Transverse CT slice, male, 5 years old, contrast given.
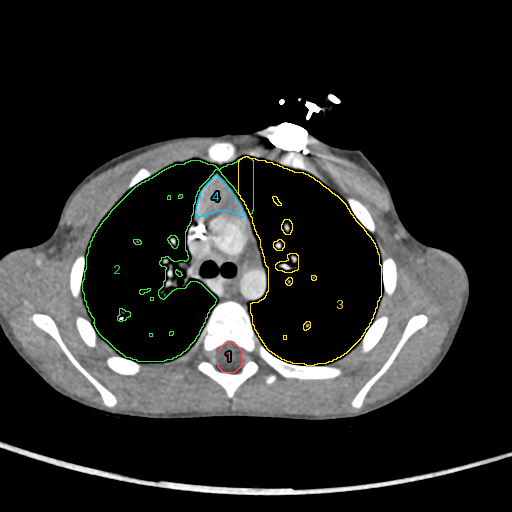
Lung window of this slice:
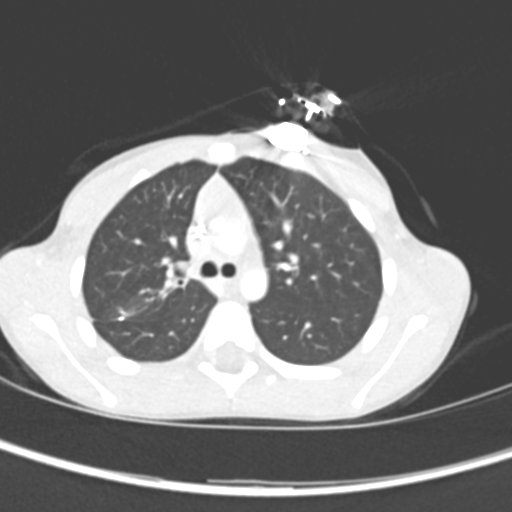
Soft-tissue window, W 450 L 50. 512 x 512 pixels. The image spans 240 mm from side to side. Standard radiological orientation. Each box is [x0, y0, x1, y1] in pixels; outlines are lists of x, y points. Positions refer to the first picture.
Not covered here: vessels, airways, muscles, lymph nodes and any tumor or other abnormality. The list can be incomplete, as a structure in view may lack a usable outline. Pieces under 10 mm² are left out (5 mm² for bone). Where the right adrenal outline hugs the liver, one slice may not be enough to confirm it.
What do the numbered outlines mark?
1: spinal canal
2: right lung
3: left lung
4: thymus
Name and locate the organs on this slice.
Right lung at outline 245,156 253,160 252,213 216,169 195,197 191,221 185,232 188,259 173,261 166,256 159,262 166,267 165,280 158,291 161,298 176,288 184,288 190,281 201,283 216,298 199,334 185,351 172,359 137,361 125,357 98,333 84,300 82,281 94,233 135,186 162,170 190,160 213,164 219,169; 40.6 cm². Thymus: outline 214,175 217,175 230,189 245,214 243,217 228,210 219,210 199,217 196,215 195,210 200,192; 2.7 cm². The spinal canal is at [217, 342, 242, 372]. The esophagus is at [224, 281, 238, 297]. Left lung: outline 244,156 313,177 346,204 375,243 381,265 381,296 373,318 361,338 332,361 306,365 281,359 266,348 254,329 250,303 265,296 268,268 252,218 238,194 238,161 with a hole 285,219 292,224 289,234 281,228 with a hole 290,253 298,256 298,268 291,272 278,270 275,265 286,261; 44.3 cm². Bones at outline 35,314 43,314 51,318 57,328 62,342 73,358 86,372 116,399 116,402 112,406 108,406 104,403 98,389 72,363 56,340 50,334 35,324 32,319 32,317; [70, 257, 84, 296]; [76, 318, 95, 346]; [108, 357, 138, 374]; [130, 169, 149, 185]; outline 249,361 252,361 257,366 257,369 236,388 233,395 230,397 226,390 219,383 201,371 198,367 202,362 207,362 211,364 217,372 238,375 242,372 244,366; [204, 302, 254, 351]; [209, 143, 233, 161]; outline 260,348 263,348 274,358 288,365 334,368 338,370 339,373 334,377 320,379 300,379 296,377 286,377 270,365 262,357 260,353; [349, 199, 374, 230]; outline 415,315 424,315 427,318 425,325 416,330 404,342 388,368 371,385 366,392 361,405 359,407 355,407 352,405 353,400 361,389 383,367 389,359 402,338 408,322; outline 381,317 387,318 385,329 376,344 369,350 364,351 364,337 375,321; [383, 259, 396, 294]. The skin surface is at outline 279,124 301,126 328,144 366,158 383,179 407,229 422,242 452,256 462,267 467,279 467,301 461,321 441,361 418,385 382,407 346,419 129,419 100,413 61,394 1,335 1,255 46,238 54,229 72,192 90,173 126,152 149,144 186,137 252,133.